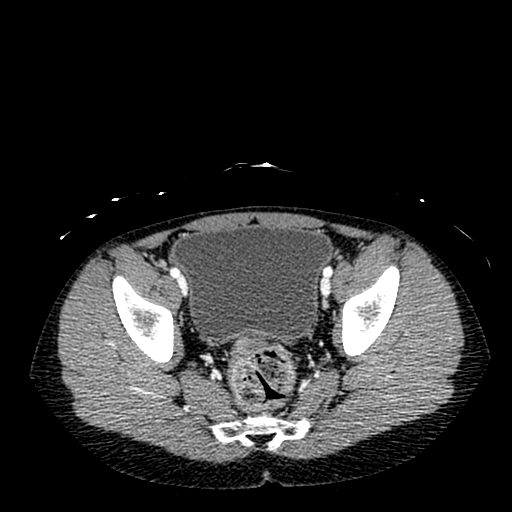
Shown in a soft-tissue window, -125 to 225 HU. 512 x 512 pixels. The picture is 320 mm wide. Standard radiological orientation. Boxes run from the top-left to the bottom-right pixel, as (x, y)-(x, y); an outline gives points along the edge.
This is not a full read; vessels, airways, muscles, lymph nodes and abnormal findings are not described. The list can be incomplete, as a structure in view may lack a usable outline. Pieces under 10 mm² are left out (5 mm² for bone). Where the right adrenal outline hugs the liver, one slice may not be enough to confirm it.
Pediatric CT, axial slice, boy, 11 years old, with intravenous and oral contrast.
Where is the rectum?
Outline (241, 337) (256, 337) (275, 342) (291, 354) (295, 366) (295, 382) (288, 401) (281, 408) (245, 412) (238, 405) (227, 382) (227, 368) (234, 344).
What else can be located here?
Urinary bladder: outline (253, 225) (308, 230) (327, 237) (331, 243) (331, 256) (317, 278) (315, 327) (308, 337) (288, 343) (261, 335) (241, 334) (219, 345) (210, 345) (202, 339) (196, 327) (188, 279) (185, 272) (169, 260) (171, 249) (178, 239) (191, 233)
Bones: outline (118, 276) (121, 276) (140, 297) (164, 307) (170, 312) (174, 332) (173, 350) (167, 361) (157, 362) (144, 353) (124, 327) (115, 304) (112, 289) (113, 281); outline (261, 416) (286, 422) (297, 422) (305, 419) (309, 423) (309, 426) (302, 437) (297, 439) (285, 439) (273, 449) (270, 449) (268, 444) (275, 437) (275, 431) (254, 434) (246, 433) (244, 436) (252, 443) (250, 445) (245, 445) (238, 439) (228, 442) (220, 441) (216, 437) (212, 428) (212, 426) (223, 423) (232, 423) (246, 420) (249, 417) (257, 418); outline (391, 266) (397, 269) (399, 281) (388, 321) (380, 334) (367, 348) (357, 355) (349, 355) (345, 352) (342, 342) (343, 307) (350, 298) (370, 288)
Skin surface: outline (260, 204) (299, 206) (377, 220) (395, 226) (421, 242) (451, 271) (467, 295) (486, 339) (488, 355) (485, 367) (457, 412) (424, 447) (404, 462) (363, 479) (316, 487) (266, 485) (237, 491) (206, 491) (159, 485) (127, 475) (100, 458) (72, 433) (48, 404) (32, 377) (32, 357) (48, 313) (73, 272) (109, 239) (134, 228) (185, 214)